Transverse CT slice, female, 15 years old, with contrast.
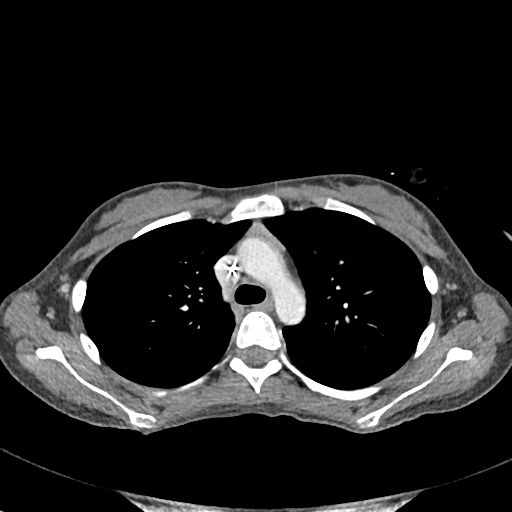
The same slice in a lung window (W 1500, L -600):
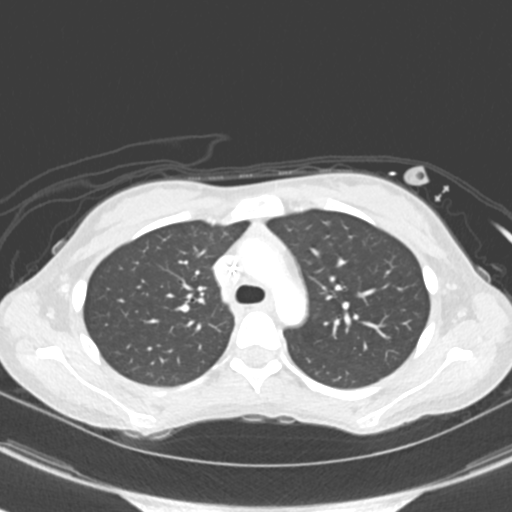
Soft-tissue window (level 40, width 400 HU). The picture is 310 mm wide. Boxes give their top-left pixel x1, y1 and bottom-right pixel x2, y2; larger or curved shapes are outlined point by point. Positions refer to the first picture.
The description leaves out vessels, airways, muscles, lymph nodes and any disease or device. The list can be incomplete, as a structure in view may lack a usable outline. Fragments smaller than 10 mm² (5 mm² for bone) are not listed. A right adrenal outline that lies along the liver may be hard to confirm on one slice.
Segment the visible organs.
Spinal canal: x1=243 y1=346 x2=268 y2=365
Right lung: outline [189, 220, 204, 220, 212, 226, 227, 226, 243, 220, 249, 222, 243, 234, 211, 267, 221, 300, 233, 315, 233, 330, 221, 356, 202, 375, 174, 387, 139, 383, 113, 369, 86, 330, 82, 307, 88, 279, 100, 261, 119, 246, 157, 228] with a hole [184, 303, 190, 307, 186, 312, 178, 309]
Left lung: outline [310, 208, 350, 214, 401, 241, 417, 259, 429, 293, 429, 316, 411, 354, 392, 373, 363, 387, 339, 389, 325, 385, 298, 368, 288, 354, 283, 330, 303, 321, 308, 299, 294, 258, 278, 238, 278, 218]
Thymus: outline [256, 223, 259, 223, 282, 245, 284, 249, 283, 253, 276, 249, 268, 241, 259, 236, 245, 236]
Esophagus: x1=259 y1=299 x2=273 y2=313
Right breast: outline [156, 188, 198, 190, 201, 193, 176, 204, 145, 211, 102, 229, 93, 229, 97, 218, 114, 204, 127, 197]
Left breast: outline [336, 182, 348, 185, 370, 183, 379, 184, 388, 190, 403, 196, 426, 218, 435, 241, 434, 242, 429, 236, 408, 221, 381, 205, 360, 199, 341, 191, 336, 186]
Skeleton: outline [49, 346, 57, 346, 61, 350, 67, 363, 84, 381, 113, 396, 120, 404, 128, 409, 140, 414, 150, 415, 155, 420, 153, 421, 148, 418, 139, 417, 136, 419, 139, 423, 144, 423, 147, 426, 149, 426, 146, 427, 133, 424, 130, 420, 128, 413, 117, 403, 113, 402, 106, 396, 82, 383, 60, 361, 52, 358, 40, 358, 37, 356, 36, 350, 38, 348, 44, 348]; x1=72 y1=281 x2=85 y2=311; outline [81, 334, 86, 336, 96, 347, 99, 363, 95, 362, 85, 351, 80, 340]; outline [183, 212, 188, 213, 189, 216, 178, 221, 173, 221, 155, 227, 134, 237, 136, 233, 152, 222, 170, 216, 174, 216]; x1=154 y1=390 x2=165 y2=395; x1=178 y1=378 x2=203 y2=393; outline [228, 356, 229, 358, 223, 364, 222, 368, 212, 369, 214, 366, 219, 364]; outline [235, 357, 240, 359, 249, 368, 261, 369, 265, 367, 269, 361, 273, 359, 277, 360, 281, 366, 277, 371, 270, 374, 262, 382, 259, 392, 256, 392, 248, 380, 242, 374, 230, 366, 230, 362]; x1=231 y1=195 x2=282 y2=221; x1=236 y1=311 x2=280 y2=349; outline [282, 354, 286, 360, 302, 375, 323, 386, 335, 390, 348, 392, 374, 387, 377, 388, 377, 390, 365, 397, 355, 400, 342, 399, 313, 390, 299, 375, 287, 366, 281, 357]; outline [328, 199, 355, 208, 369, 217, 373, 222, 346, 211, 325, 207]; outline [453, 347, 458, 347, 463, 350, 469, 350, 472, 353, 472, 356, 468, 360, 454, 360, 450, 362, 431, 381, 423, 387, 399, 399, 385, 410, 379, 416, 377, 422, 374, 425, 368, 425, 373, 420, 373, 416, 362, 422, 358, 421, 360, 418, 386, 406, 403, 393, 427, 381, 436, 373, 445, 361, 448, 352]; outline [431, 323, 434, 325, 434, 331, 431, 339, 425, 349, 419, 355, 416, 356, 415, 354, 420, 337]; x1=423 y1=266 x2=437 y2=293
Outer skin contour: outline [321, 174, 372, 176, 407, 189, 437, 217, 482, 278, 510, 300, 510, 372, 481, 397, 458, 409, 423, 415, 369, 433, 267, 415, 217, 417, 156, 433, 138, 433, 94, 425, 62, 413, 28, 390, 1, 366, 1, 299, 38, 274, 84, 220, 110, 198, 155, 182, 185, 181, 237, 187]